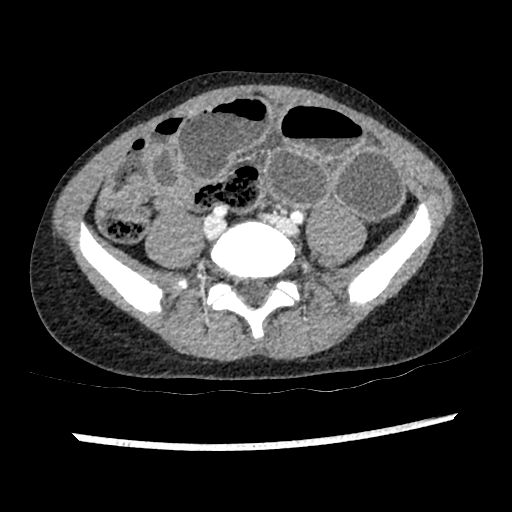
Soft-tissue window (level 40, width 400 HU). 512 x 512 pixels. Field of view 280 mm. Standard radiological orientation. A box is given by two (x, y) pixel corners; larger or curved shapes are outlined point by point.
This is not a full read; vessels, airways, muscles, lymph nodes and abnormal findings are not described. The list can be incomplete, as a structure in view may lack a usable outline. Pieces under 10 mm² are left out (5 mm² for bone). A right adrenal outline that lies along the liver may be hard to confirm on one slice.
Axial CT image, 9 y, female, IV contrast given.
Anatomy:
Large intestine at (94, 207)-(150, 243); outline (244, 163) (256, 164) (261, 170) (264, 183) (263, 198) (250, 212) (236, 213) (222, 203) (214, 205) (207, 213) (195, 213) (186, 206) (186, 199) (194, 188) (201, 184) (225, 178) (233, 169). Small intestine at outline (245, 95) (268, 98) (281, 108) (313, 102) (351, 116) (369, 140) (398, 167) (406, 192) (403, 205) (380, 220) (363, 219) (332, 197) (308, 209) (289, 207) (269, 193) (264, 180) (268, 154) (261, 152) (235, 161) (221, 177) (196, 184) (177, 205) (164, 208) (96, 207) (105, 178) (135, 138) (170, 116) (191, 114). The bones are at outline (82, 224) (96, 242) (110, 255) (161, 290) (159, 311) (146, 313) (134, 307) (86, 259) (80, 249) (79, 238); outline (281, 281) (292, 283) (296, 287) (299, 298) (295, 299) (291, 305) (282, 305) (273, 309) (263, 319) (261, 323) (263, 335) (258, 338) (254, 337) (248, 321) (242, 315) (229, 309) (214, 309) (212, 305) (207, 302) (210, 289) (215, 285) (225, 284) (230, 287) (246, 307) (252, 310) (257, 310) (265, 304) (271, 293) (277, 288) (277, 284); outline (248, 222) (276, 229) (293, 246) (293, 259) (280, 272) (271, 276) (240, 277) (219, 266) (212, 259) (212, 249) (223, 235) (230, 228); outline (421, 204) (425, 206) (430, 221) (430, 231) (426, 238) (404, 261) (390, 278) (387, 285) (375, 297) (362, 304) (350, 301) (348, 290) (350, 284) (401, 237) (412, 222). Skin surface at outline (218, 71) (299, 72) (337, 80) (380, 105) (442, 159) (459, 185) (475, 221) (482, 249) (482, 275) (469, 314) (440, 345) (421, 357) (384, 368) (297, 379) (212, 381) (147, 379) (112, 373) (74, 355) (50, 334) (32, 297) (30, 258) (40, 220) (56, 185) (90, 146) (139, 107) (185, 80).